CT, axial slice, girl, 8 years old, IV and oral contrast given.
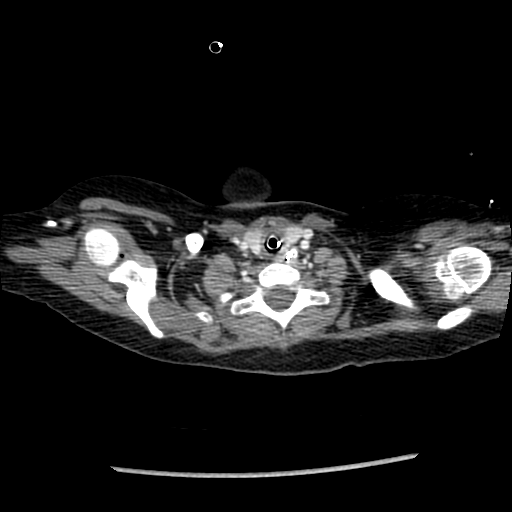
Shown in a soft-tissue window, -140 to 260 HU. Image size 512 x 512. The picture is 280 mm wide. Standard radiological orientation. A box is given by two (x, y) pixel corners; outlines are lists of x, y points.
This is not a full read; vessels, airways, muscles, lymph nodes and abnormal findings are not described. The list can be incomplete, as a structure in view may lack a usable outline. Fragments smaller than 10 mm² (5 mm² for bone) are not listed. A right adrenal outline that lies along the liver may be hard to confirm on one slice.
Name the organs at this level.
Spinal canal and esophagus.
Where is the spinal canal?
Outline (273, 284) (287, 285) (293, 291) (293, 301) (291, 305) (284, 311) (275, 311) (271, 309) (265, 301) (266, 289).
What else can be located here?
Esophagus: (278, 246)-(298, 265)
Bones: outline (93, 229) (101, 229) (108, 232) (117, 242) (117, 255) (115, 259) (109, 264) (99, 264) (86, 253) (87, 246) (85, 237) (86, 234); outline (128, 260) (134, 261) (143, 268) (155, 269) (155, 293) (150, 296) (147, 301) (147, 311) (154, 325) (162, 333) (160, 337) (154, 335) (142, 319) (128, 305) (126, 293) (129, 288) (124, 283) (111, 281) (108, 278) (111, 272); (185, 233)-(203, 253); (198, 312)-(211, 321); (221, 294)-(231, 302); outline (297, 287) (318, 292) (325, 292) (329, 300) (327, 303) (322, 302) (302, 308) (294, 314) (284, 326) (277, 320) (264, 315) (261, 312) (248, 311) (244, 313) (233, 313) (231, 311) (232, 302) (250, 296) (259, 288) (263, 292) (261, 295) (263, 301) (269, 307) (274, 311) (286, 310) (291, 305) (298, 292) (296, 289) (290, 288); outline (274, 263) (289, 265) (297, 270) (299, 278) (288, 285) (278, 283) (270, 287) (262, 285) (259, 281) (260, 272) (265, 267); outline (376, 270) (383, 270) (391, 277) (401, 288) (410, 303) (409, 305) (404, 305) (387, 299) (381, 296) (376, 291) (370, 277) (370, 274); outline (465, 246) (476, 248) (487, 256) (490, 263) (490, 272) (485, 281) (473, 291) (469, 293) (463, 291) (457, 297) (450, 297) (444, 290) (446, 287) (444, 282) (435, 275) (437, 267) (434, 264) (440, 260) (445, 262) (452, 250); outline (463, 307) (467, 307) (471, 310) (469, 314) (460, 322) (447, 328) (441, 328) (438, 326) (438, 321) (442, 317) (450, 312)
Skin surface: outline (239, 161) (258, 167) (280, 196) (335, 209) (354, 209) (381, 198) (407, 193) (441, 194) (501, 209) (510, 216) (511, 282) (510, 301) (498, 331) (479, 345) (440, 359) (381, 363) (310, 375) (265, 375) (153, 360) (97, 337) (52, 309) (1, 287) (1, 220) (5, 217) (43, 206) (83, 180) (106, 175) (143, 178) (207, 201) (216, 195) (229, 168)